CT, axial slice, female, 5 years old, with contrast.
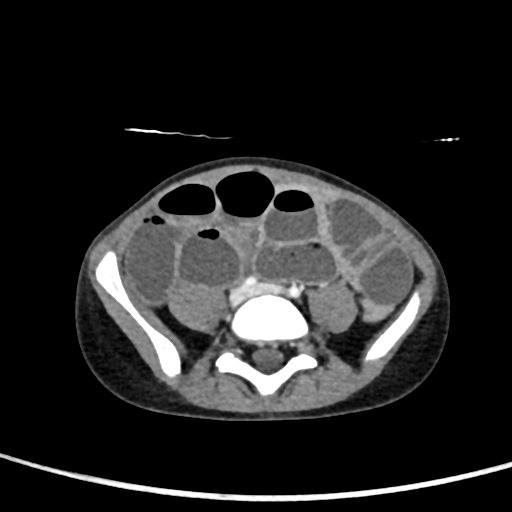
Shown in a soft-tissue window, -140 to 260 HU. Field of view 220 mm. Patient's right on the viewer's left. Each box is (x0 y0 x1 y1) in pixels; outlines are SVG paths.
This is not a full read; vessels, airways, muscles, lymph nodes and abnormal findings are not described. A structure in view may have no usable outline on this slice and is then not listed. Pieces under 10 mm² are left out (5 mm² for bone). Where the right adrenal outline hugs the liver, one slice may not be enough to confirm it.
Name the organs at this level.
Small intestine and large intestine.
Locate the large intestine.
Outline M360 297H364L370 300L377 307H393L394 309L381 321L373 324L366 323L362 320V306L359 301Z.
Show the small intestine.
Outline M248 169L259 170L281 185L301 186L321 194L351 198L367 207L411 256L414 280L408 295L395 305L382 306L341 275L319 285L275 283L250 275L222 289L176 283L162 305L144 303L126 278L123 259L148 210L174 186L192 181L215 182L226 174Z.
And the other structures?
- Bones: outline M108 252H112L115 255L119 278L131 304L143 319L165 337L176 349L179 358V372L173 376H169L162 369L156 349L146 331L98 281L96 269Z; outline M226 352L231 353L240 361L265 375L274 374L283 368L292 358L301 354L312 357L316 361V364L311 368L296 370L272 393L264 395L247 378L237 373L221 372L219 370L216 365V361Z; outline M267 295H274L290 302L304 319L307 331L299 337L290 339L256 340L239 336L232 327L236 312L253 297Z; outline M416 293L419 299V304L415 316L408 327L383 355L375 359H366L367 353L373 344L400 316L414 294Z
- Skin surface: outline M219 159H281L325 170L377 197L420 233L437 256L447 281L449 324L437 362L417 387L391 403L364 411L311 419L243 422L149 411L119 398L98 380L84 358L75 325L76 285L90 244L110 222L150 192L198 165Z